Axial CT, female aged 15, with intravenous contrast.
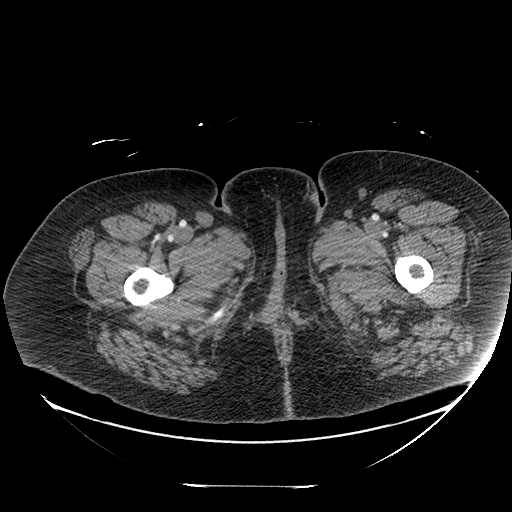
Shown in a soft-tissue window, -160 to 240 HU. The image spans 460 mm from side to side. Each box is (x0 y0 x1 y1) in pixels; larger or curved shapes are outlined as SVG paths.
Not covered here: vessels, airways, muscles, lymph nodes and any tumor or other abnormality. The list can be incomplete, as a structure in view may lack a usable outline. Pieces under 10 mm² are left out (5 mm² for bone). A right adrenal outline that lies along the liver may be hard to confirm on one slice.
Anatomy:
Right proximal femur: (124 267 173 305). Left proximal femur at (394 255 433 292). The other bones are at (215 312 221 317). The skin surface is at outline M357 150L407 152L455 166L477 180L508 215L511 225L510 293L492 355L468 388L447 389L351 417L218 425L144 415L24 362L9 323L3 288L15 260L31 236L51 210L71 192L107 176L155 168L195 170L218 184H224L245 170L270 166L291 168L313 176L332 157Z.